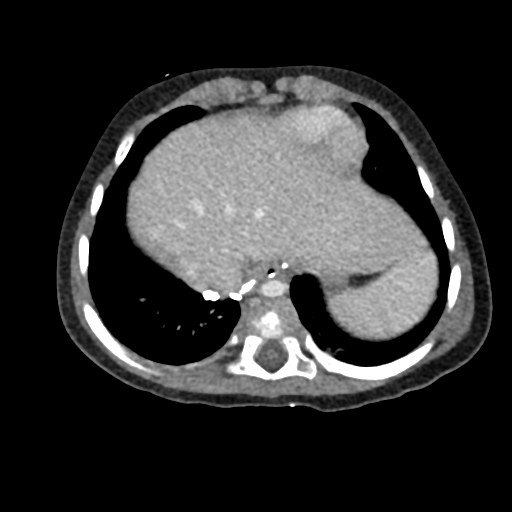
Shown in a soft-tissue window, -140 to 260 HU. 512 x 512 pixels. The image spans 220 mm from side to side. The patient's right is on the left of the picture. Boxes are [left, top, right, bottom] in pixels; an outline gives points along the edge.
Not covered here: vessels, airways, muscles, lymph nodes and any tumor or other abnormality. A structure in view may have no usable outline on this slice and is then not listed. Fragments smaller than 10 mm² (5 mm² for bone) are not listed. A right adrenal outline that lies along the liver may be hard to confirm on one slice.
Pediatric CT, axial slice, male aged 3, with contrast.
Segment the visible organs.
- Spinal canal: outline 269,339 277,341 282,345 287,353 286,361 275,371 269,371 265,369 258,363 256,359 259,349
- Right lung: outline 186,106 199,109 201,114 168,130 143,155 124,191 121,225 132,248 150,267 181,282 206,302 235,301 239,315 227,338 212,352 193,361 165,363 134,350 121,341 104,321 90,287 90,242 104,196 139,136 154,121
- Left lung: outline 354,103 379,113 404,143 421,185 438,214 450,261 445,306 429,335 405,355 371,366 346,363 320,349 300,323 289,297 289,285 295,276 305,272 315,274 326,288 329,308 335,318 351,332 370,338 386,338 409,328 421,318 434,297 436,259 425,239 396,205 378,195 364,180 368,144 352,111
- Heart: outline 312,104 333,105 349,116 362,130 366,147 361,159 356,164 341,163 320,153 293,136 277,117 298,106
- Esophagus: [258, 262, 282, 281]
- Liver: outline 238,109 257,110 274,118 302,144 349,167 362,183 389,198 407,215 427,247 379,272 348,273 296,261 257,260 247,267 240,286 233,291 195,290 148,253 135,238 128,221 130,188 146,156 164,138 199,120
- Spleen: outline 428,249 435,256 436,290 429,309 415,324 385,339 366,339 350,333 334,318 327,303 334,293 363,286
- Bones: [79, 236, 88, 273]; outline 86,304 91,307 95,312 105,329 124,351 126,356 132,361 139,364 144,369 133,366 119,358 99,339 86,320 84,313 84,306; [91, 185, 102, 214]; [115, 136, 132, 164]; outline 250,335 261,338 261,342 256,348 252,358 268,373 275,373 287,362 289,354 283,339 291,337 297,341 301,353 314,363 316,370 315,375 312,378 302,375 289,375 276,379 265,379 244,373 234,373 229,368 241,360 245,339; [255, 311, 280, 336]; outline 308,335 321,352 340,362 359,367 375,367 388,364 406,356 428,343 431,344 431,346 419,360 395,375 382,379 361,379 338,372 329,371 318,361 315,355 306,346 305,342; [418, 167, 433, 197]; [442, 218, 454, 249]; [448, 265, 460, 307]
- Skin surface: outline 292,65 332,66 368,76 397,94 420,119 461,189 481,237 492,297 491,320 482,344 465,363 426,386 383,401 337,411 185,403 154,395 121,381 76,345 62,321 57,299 56,268 62,223 98,140 126,102 165,78 208,68